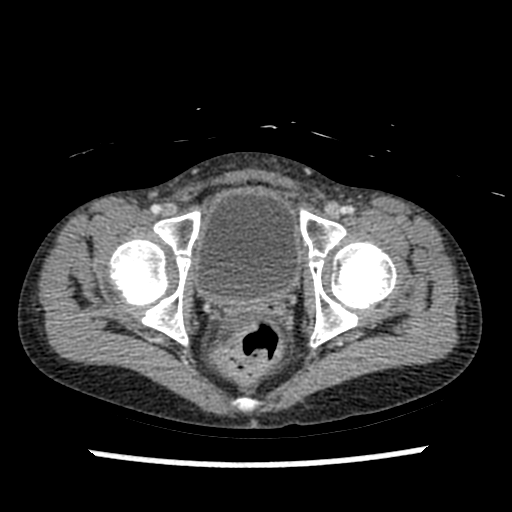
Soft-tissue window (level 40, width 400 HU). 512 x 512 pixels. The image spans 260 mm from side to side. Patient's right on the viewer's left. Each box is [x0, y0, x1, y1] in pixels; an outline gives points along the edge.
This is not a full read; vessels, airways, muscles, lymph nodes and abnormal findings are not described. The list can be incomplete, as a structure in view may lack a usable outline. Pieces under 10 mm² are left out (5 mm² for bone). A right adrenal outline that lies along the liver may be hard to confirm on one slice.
CT, axial slice, 9-year-old girl, with intravenous and oral contrast.
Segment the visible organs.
- Urinary bladder: outline 227,189 267,190 292,206 298,227 300,271 297,284 284,297 223,303 209,300 197,292 194,274 202,228 212,202
- Rectum: outline 258,316 268,317 278,325 282,338 281,357 277,365 251,390 242,391 213,365 208,358 208,352 226,335
- Right femoral head: outline 135,240 144,240 154,244 164,255 165,288 159,297 144,303 129,302 121,293 110,272 111,260 116,250 121,245
- Left femoral head: outline 353,243 369,244 381,250 391,261 395,274 393,289 382,299 364,307 349,305 338,298 332,288 334,260 344,247
- Other bones: outline 194,211 199,212 200,215 197,236 192,244 190,254 179,254 181,257 190,260 182,292 182,319 187,337 187,343 183,344 164,332 144,324 142,318 147,310 172,295 179,284 177,255 173,248 154,231 154,226 162,220; [237, 398, 255, 407]; [300, 210, 345, 258]; outline 320,260 323,260 320,276 323,291 331,300 338,303 349,312 355,314 357,316 357,323 353,327 338,333 314,347 310,343 315,343 317,340 315,337 313,339 311,338 316,323 316,304 314,279 309,263 310,261 316,262
- Skin surface: outline 244,151 283,156 338,182 396,194 421,206 446,227 469,263 482,309 482,331 477,351 456,379 431,395 381,413 324,425 237,431 185,425 130,411 68,389 48,378 32,363 18,333 18,300 28,266 53,226 76,207 99,196 152,186 208,158